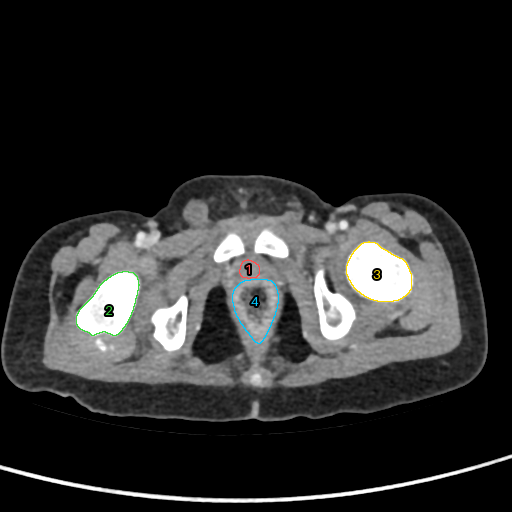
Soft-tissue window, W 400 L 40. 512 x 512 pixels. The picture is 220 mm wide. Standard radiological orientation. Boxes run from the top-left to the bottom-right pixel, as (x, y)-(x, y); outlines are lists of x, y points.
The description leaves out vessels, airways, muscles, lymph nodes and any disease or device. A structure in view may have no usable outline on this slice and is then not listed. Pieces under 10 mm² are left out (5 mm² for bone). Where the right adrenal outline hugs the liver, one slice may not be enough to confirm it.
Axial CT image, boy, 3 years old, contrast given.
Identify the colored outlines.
1: prostate
2: right proximal femur
3: left proximal femur
4: rectum
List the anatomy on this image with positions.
[{"structure": "rectum", "location": ["(232, 279)-(278, 343)"]},
{"structure": "prostate", "location": ["(239, 259)-(259, 278)"]},
{"structure": "right proximal femur", "location": ["outline (122, 271) (133, 272) (137, 276) (139, 284) (133, 310) (125, 326) (116, 335) (104, 331) (91, 335) (80, 329) (76, 324) (76, 315) (79, 309) (104, 280)"]},
{"structure": "left proximal femur", "location": ["outline (368, 241) (377, 243) (406, 262) (411, 273) (411, 289) (402, 298) (393, 301) (370, 299) (357, 291) (348, 279) (346, 265) (351, 254) (361, 243)"]},
{"structure": "other bones", "location": ["(152, 296)-(187, 350)", "(214, 234)-(243, 262)", "(255, 230)-(288, 257)", "outline (320, 270) (322, 271) (322, 277) (328, 291) (332, 294) (337, 293) (347, 300) (353, 308) (355, 315) (348, 331) (337, 339) (328, 339) (323, 335) (320, 329) (318, 307) (314, 293) (316, 276)"]},
{"structure": "skin surface", "location": ["outline (218, 174) (282, 178) (331, 201) (369, 194) (408, 193) (441, 207) (464, 233) (481, 283) (487, 350) (478, 373) (468, 383) (450, 392) (372, 413) (226, 423) (103, 415) (62, 397) (23, 389) (1, 374) (1, 317) (24, 258) (45, 232) (67, 220) (99, 212) (152, 211) (186, 182)"]}]